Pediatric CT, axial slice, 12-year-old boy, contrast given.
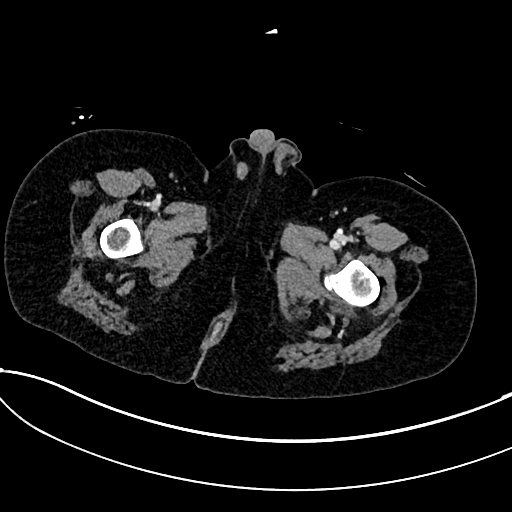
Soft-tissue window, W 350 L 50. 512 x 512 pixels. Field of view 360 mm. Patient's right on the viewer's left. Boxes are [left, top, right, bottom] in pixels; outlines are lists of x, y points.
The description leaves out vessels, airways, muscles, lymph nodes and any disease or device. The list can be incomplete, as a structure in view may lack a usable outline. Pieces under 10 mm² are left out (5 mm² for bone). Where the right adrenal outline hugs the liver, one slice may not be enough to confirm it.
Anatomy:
Gonad (testis): [274, 142, 297, 160]
Bones: [100, 219, 142, 258]; [324, 260, 379, 306]
Skin surface: outline 100,128 143,130 173,136 186,143 208,165 221,160 235,141 255,131 266,130 297,148 302,169 319,184 373,176 415,187 453,217 471,252 477,303 473,324 462,350 440,372 398,387 344,397 270,399 266,396 222,395 189,383 173,383 134,373 29,323 14,308 2,269 2,240 12,203 27,174 45,154 79,132